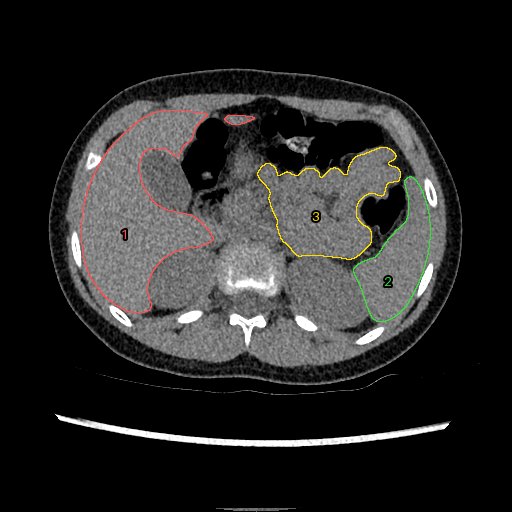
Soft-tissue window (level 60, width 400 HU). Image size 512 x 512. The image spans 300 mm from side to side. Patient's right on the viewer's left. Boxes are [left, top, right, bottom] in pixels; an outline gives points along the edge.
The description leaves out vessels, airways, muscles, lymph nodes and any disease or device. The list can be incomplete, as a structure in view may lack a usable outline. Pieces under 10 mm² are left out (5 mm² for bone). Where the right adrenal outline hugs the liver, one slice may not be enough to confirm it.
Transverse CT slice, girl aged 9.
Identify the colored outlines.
1: liver
2: spleen
3: small intestine
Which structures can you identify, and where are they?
Spinal canal: [232, 289, 263, 314]. The liver is at outline 161,110 207,115 196,126 191,140 178,156 162,148 151,148 143,153 139,163 143,186 161,207 196,217 213,239 166,256 148,281 150,309 131,312 108,300 88,274 81,244 82,210 92,176 107,150 138,120; [224, 115, 254, 124]; 50.5 cm². Gallbladder: [141, 149, 190, 209]; 7.5 cm². Spleen at outline 409,176 419,184 427,204 430,222 428,254 419,282 406,306 394,317 376,321 368,311 353,268 374,257 406,220 408,197 404,180; 19.4 cm². Stomach at [232, 149, 255, 179]; 2.0 cm². Pancreas: [228, 188, 259, 228]; 3.4 cm². The duodenum is at [194, 183, 232, 240]; 5.0 cm². Small intestine at outline 379,147 387,147 395,153 395,158 388,163 399,169 400,177 386,185 383,195 369,193 357,204 356,216 371,231 370,244 351,259 296,255 280,238 268,199 269,190 257,175 260,167 270,163 278,175 286,171 297,175 305,168 314,168 321,177 333,167 346,174 355,156; 32.5 cm². The large intestine is at outline 207,117 220,119 228,128 229,133 225,146 227,159 217,181 212,187 208,189 194,189 181,167 180,159 184,148 192,142 197,128; outline 285,106 321,119 373,122 381,128 383,141 372,149 351,155 326,169 312,166 300,170 287,169 266,157 265,148 273,141 265,139 258,132 258,122 262,116; outline 393,183 398,183 403,187 406,203 396,223 384,236 381,236 376,227 365,223 359,218 357,211 360,203 365,197 369,195 382,197 386,193 388,186; 33.2 cm². The right adrenal gland is at [206, 244, 220, 248]. Right kidney at outline 190,249 207,250 215,255 216,261 209,281 192,301 181,307 166,308 158,306 152,301 149,294 152,275 168,257; 10.0 cm². Left kidney at outline 305,257 330,260 352,275 366,311 361,321 349,327 329,327 313,319 300,307 290,289 288,268 295,260; 14.1 cm². Bones at [71, 232, 81, 265]; [87, 153, 100, 168]; [110, 306, 131, 326]; [178, 310, 201, 323]; outline 271,275 273,275 273,285 270,286 268,289 261,289 251,286 236,287 228,285 227,283 228,279 234,284 238,280 251,278 257,282 261,281 267,284 269,282 269,278; outline 232,314 238,314 246,319 251,319 257,315 261,315 266,323 263,327 255,325 251,329 249,341 246,344 245,335 242,327 239,324 232,325 230,323 230,316; [296, 316, 316, 331]; [357, 327, 383, 344]; [418, 264, 433, 295]; [424, 179, 436, 206]. Skin surface: outline 223,68 314,74 382,90 409,105 435,141 459,199 459,264 451,290 434,321 410,348 381,369 342,383 314,387 237,377 181,377 144,367 117,354 86,326 68,303 52,262 48,220 56,180 72,143 106,102 138,82 169,74.